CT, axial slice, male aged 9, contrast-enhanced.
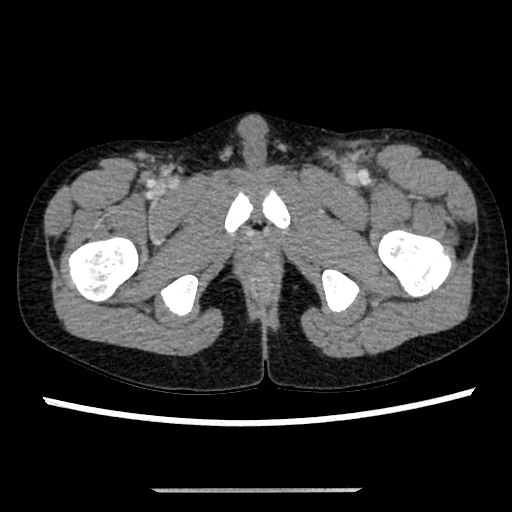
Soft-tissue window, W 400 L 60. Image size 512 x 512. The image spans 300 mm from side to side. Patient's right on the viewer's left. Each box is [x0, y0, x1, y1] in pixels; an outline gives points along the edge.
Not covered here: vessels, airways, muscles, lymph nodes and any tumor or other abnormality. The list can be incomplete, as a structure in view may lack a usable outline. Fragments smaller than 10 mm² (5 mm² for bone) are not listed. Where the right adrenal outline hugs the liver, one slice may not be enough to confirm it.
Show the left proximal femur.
Outline 393,230 403,230 435,239 447,252 451,262 450,270 442,283 430,293 418,297 409,295 396,275 380,259 377,251 378,244 386,233; 11.8 cm².
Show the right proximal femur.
Outline 113,237 127,238 133,243 137,252 137,267 109,297 101,301 92,301 76,287 69,269 69,257 87,242; 11.3 cm².
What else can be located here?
Other bones: [161, 274, 198, 315]; [225, 193, 252, 232]; [262, 190, 290, 228]; [322, 269, 359, 311]
Skin surface: outline 247,112 261,112 345,132 373,128 412,130 438,138 461,152 491,190 510,244 510,298 497,322 477,339 438,361 395,379 336,392 304,391 272,383 219,394 156,391 102,375 40,342 27,328 20,313 16,271 26,215 36,193 52,171 69,157 93,146 120,140 172,140